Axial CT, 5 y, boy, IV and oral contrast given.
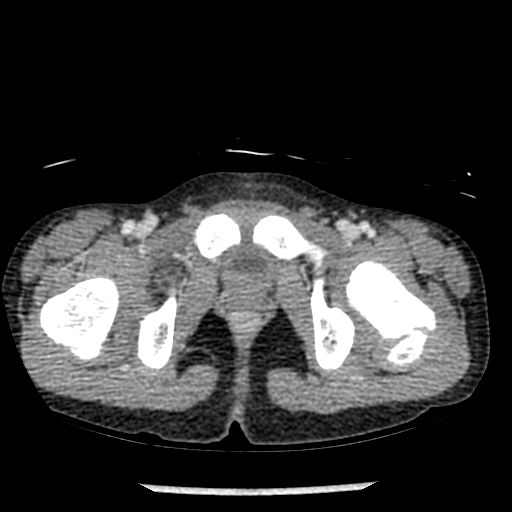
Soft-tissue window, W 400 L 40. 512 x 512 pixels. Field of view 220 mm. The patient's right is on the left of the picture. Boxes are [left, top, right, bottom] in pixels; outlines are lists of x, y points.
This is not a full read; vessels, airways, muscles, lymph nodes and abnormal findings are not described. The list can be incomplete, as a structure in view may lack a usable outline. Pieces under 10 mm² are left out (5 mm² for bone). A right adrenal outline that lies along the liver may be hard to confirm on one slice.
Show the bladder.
At [231, 246, 266, 273].
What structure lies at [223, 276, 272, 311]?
Prostate gland.
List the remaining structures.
- Upper right femur: outline 100,276 116,277 120,281 117,311 102,346 94,351 85,352 49,337 39,324 40,310 45,301 87,279
- Rectum: [229, 313, 268, 337]
- Upper left femur: outline 366,261 379,262 424,303 435,317 433,333 425,340 420,356 411,363 391,362 389,356 397,339 384,337 350,302 346,290 348,275 356,266
- Remaining bones: [64, 345, 99, 357]; [138, 297, 176, 368]; [195, 214, 240, 258]; outline 270,215 285,218 307,242 315,246 315,249 319,249 323,254 319,264 312,254 307,251 300,252 289,259 280,258 260,243 255,242 253,240 255,226 261,219; [311, 279, 354, 369]
- Body surface (skin): outline 224,171 290,174 349,200 421,216 456,233 469,246 481,269 489,321 487,360 471,391 454,404 382,431 334,441 282,446 262,445 237,435 211,443 193,444 122,433 74,419 51,406 22,359 1,303 1,270 18,241 33,224 57,210 81,204 144,201 194,177